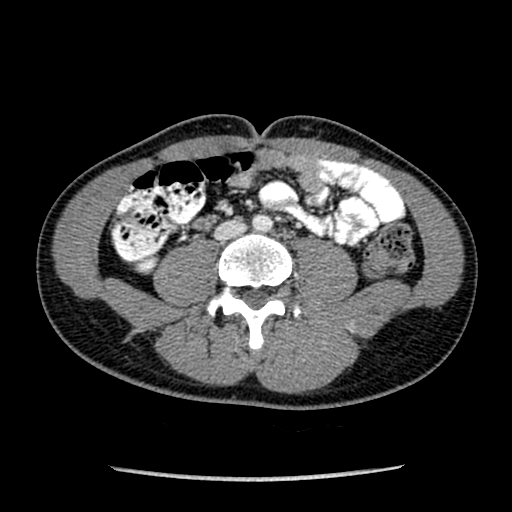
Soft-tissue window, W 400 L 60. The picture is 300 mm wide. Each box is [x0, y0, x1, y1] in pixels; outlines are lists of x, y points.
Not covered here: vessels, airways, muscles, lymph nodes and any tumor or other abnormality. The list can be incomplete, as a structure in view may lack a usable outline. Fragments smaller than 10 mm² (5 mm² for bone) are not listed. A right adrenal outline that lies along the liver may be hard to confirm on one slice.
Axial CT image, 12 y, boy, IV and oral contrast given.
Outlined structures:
Large bowel at outline 183,159 191,160 202,172 206,183 205,203 193,219 164,241 154,273 140,275 118,255 109,241 112,216 137,176 160,164; outline 394,221 405,222 411,228 410,247 415,260 413,266 401,275 391,274 382,277 368,277 364,275 362,273 361,263 366,246 376,237 381,227; area 32.3 cm². Small bowel at outline 255,147 371,168 394,186 407,215 382,223 354,247 341,245 331,238 317,237 291,214 265,209 260,203 258,192 272,179 284,181 304,199 302,186 291,169 261,171 251,187 233,189 209,182 195,161 with a hole 334,184 355,193 341,198 337,206 327,212 324,206; area 36.6 cm². The bone is at outline 226,288 229,288 229,293 233,297 240,299 253,310 262,308 272,300 279,300 283,304 283,314 280,315 276,313 270,313 263,320 261,325 263,342 260,347 256,349 250,347 249,326 246,319 239,312 233,312 226,315 223,312 223,308 220,304 216,307 213,315 208,311 211,301 218,299 224,293; outline 251,234 272,239 284,247 288,253 292,262 291,272 277,285 263,283 258,286 249,284 228,285 220,277 218,264 224,250 236,240. Body surface (skin) at outline 205,114 238,116 256,126 265,126 294,115 333,120 395,152 447,193 473,236 477,284 465,329 451,352 434,370 407,387 362,403 312,410 270,409 183,399 139,387 93,366 61,339 44,311 36,279 38,239 53,203 78,176 101,160 168,126.